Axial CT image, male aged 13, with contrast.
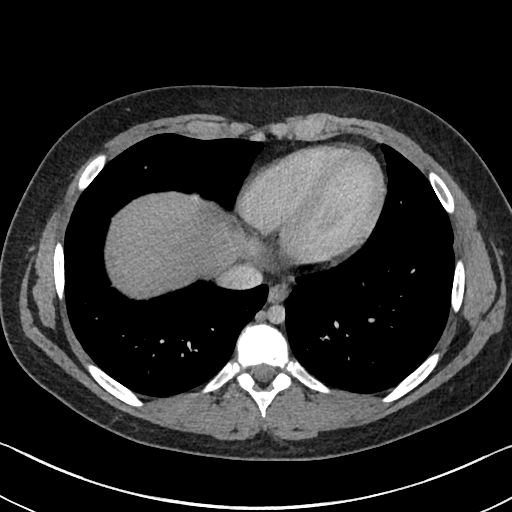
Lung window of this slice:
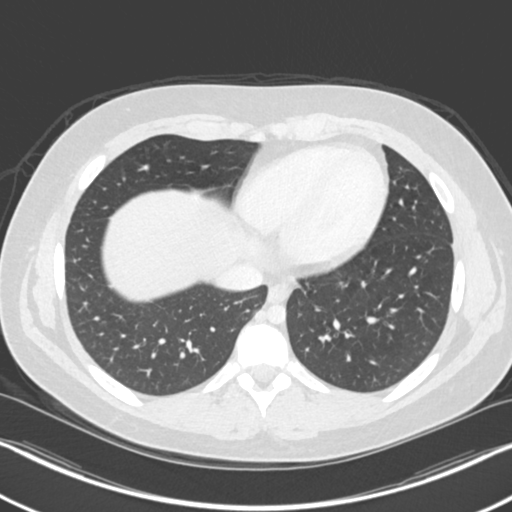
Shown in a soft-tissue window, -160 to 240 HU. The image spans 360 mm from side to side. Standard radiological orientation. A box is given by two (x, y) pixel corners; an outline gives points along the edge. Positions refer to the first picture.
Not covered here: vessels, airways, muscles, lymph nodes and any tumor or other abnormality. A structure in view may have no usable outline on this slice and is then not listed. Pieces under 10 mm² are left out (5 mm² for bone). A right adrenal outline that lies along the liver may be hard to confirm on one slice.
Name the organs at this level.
Spinal canal, right lung, left lung, heart, esophagus and liver.
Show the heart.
Outline (325, 142) (360, 146) (375, 158) (381, 169) (385, 194) (369, 234) (362, 244) (356, 244) (331, 259) (293, 264) (276, 273) (255, 266) (242, 251) (235, 220) (238, 194) (244, 182) (255, 170) (272, 160).
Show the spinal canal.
Outline (259, 365) (267, 365) (274, 369) (275, 373) (270, 380) (266, 382) (260, 381) (255, 378) (253, 371).
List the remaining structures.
- Right lung: outline (158, 134) (177, 134) (196, 140) (231, 138) (257, 142) (261, 146) (228, 207) (197, 190) (164, 189) (132, 198) (109, 218) (101, 248) (103, 269) (109, 286) (128, 300) (147, 302) (197, 282) (236, 291) (250, 290) (262, 284) (267, 287) (265, 302) (241, 328) (223, 366) (202, 383) (171, 395) (148, 395) (135, 391) (107, 373) (88, 354) (68, 316) (64, 268) (66, 229) (82, 193) (117, 156) with a hole (188, 340) (198, 349) (196, 352) (186, 347)
- Left lung: outline (384, 145) (400, 154) (425, 177) (445, 211) (453, 236) (453, 278) (447, 318) (427, 356) (396, 383) (378, 391) (361, 393) (327, 383) (298, 360) (288, 338) (286, 301) (292, 291) (300, 287) (298, 278) (339, 266) (361, 250) (372, 235) (388, 195) with a hole (335, 319) (340, 323) (337, 329) (333, 326) with a hole (326, 334) (330, 338) (322, 341) (319, 337)
- Esophagus: outline (278, 284) (286, 285) (288, 288) (288, 294) (279, 302) (269, 302) (269, 289) (272, 286)
- Liver: outline (159, 193) (186, 194) (219, 206) (232, 218) (240, 255) (220, 271) (139, 299) (120, 290) (108, 273) (108, 236) (112, 222) (121, 210) (143, 197)
- Skeleton: outline (58, 244) (61, 246) (63, 254) (63, 288) (61, 297) (59, 296) (56, 290) (53, 267) (54, 252); outline (100, 156) (104, 158) (102, 167) (89, 183) (81, 188) (79, 186) (79, 180) (81, 175) (89, 164); outline (90, 366) (97, 368) (122, 385) (130, 391) (141, 404) (132, 405) (110, 393) (94, 378) (89, 369); outline (229, 363) (232, 365) (234, 363) (237, 364) (239, 370) (218, 387) (205, 391) (206, 387) (214, 379) (214, 383) (217, 384) (227, 375) (225, 372) (221, 372); outline (261, 324) (275, 329) (285, 341) (287, 361) (282, 367) (265, 362) (243, 366) (239, 361) (238, 343) (241, 336) (248, 327); outline (243, 373) (246, 373) (251, 377) (253, 380) (252, 389) (257, 392) (271, 391) (273, 389) (273, 381) (281, 373) (285, 374) (290, 379) (290, 383) (288, 386) (279, 390) (275, 394) (266, 406) (265, 415) (263, 416) (257, 402) (251, 394) (241, 386) (238, 380) (238, 376); outline (290, 362) (294, 364) (297, 363) (300, 366) (301, 369) (296, 370) (296, 373) (298, 375) (310, 383) (313, 382) (311, 379) (314, 379) (324, 386) (327, 389) (327, 391) (325, 392) (314, 389) (301, 381) (288, 370) (287, 367); outline (434, 355) (437, 356) (435, 365) (418, 384) (395, 399) (390, 401) (384, 400) (408, 376); outline (432, 173) (436, 175) (444, 183) (449, 191) (453, 200) (453, 209) (451, 211) (448, 211) (439, 199) (430, 180) (430, 174); outline (458, 263) (461, 263) (463, 267) (464, 285) (461, 303) (456, 310) (452, 304) (452, 290) (454, 283) (454, 275)
- Outer skin contour: outline (196, 84) (258, 88) (347, 86) (376, 90) (426, 108) (471, 145) (511, 206) (511, 365) (482, 399) (441, 423) (363, 451) (303, 461) (237, 461) (169, 451) (130, 441) (71, 409) (22, 368) (1, 333) (0, 253) (12, 218) (39, 165) (56, 141) (96, 108) (143, 90)